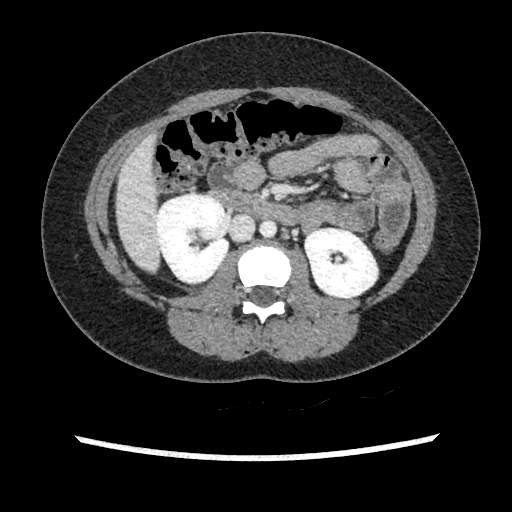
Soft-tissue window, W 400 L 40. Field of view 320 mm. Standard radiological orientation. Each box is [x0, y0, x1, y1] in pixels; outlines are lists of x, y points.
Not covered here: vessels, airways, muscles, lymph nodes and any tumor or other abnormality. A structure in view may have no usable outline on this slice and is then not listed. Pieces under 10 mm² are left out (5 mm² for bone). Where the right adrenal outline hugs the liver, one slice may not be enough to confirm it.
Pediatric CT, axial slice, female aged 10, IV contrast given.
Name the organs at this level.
Vertebral canal, liver, duodenum, small bowel, large bowel, right kidney and left kidney.
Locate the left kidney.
Outline 327,227 340,228 353,233 371,251 377,262 378,278 371,286 354,297 341,298 329,295 314,282 304,249 304,239 310,232.
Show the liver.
Outline 154,133 152,172 157,195 154,234 159,262 157,270 151,273 140,268 122,244 116,219 116,198 122,165 139,143.
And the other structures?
- Vertebral canal: [249, 286, 276, 307]
- Duodenum: outline 214,190 234,190 275,204 290,206 298,211 298,222 295,225 284,225 273,219 258,221 249,213 224,207 217,199 208,193 209,191
- Small bowel: outline 354,132 377,137 399,163 411,185 409,222 401,237 390,235 377,225 368,231 358,232 324,223 303,233 298,205 323,197 340,201 366,197 340,185 330,160 300,173 270,177 251,191 213,189 208,185 207,171 214,162 250,161 265,165 279,152 300,149 324,138
- Large bowel: outline 270,97 329,108 344,117 343,128 333,135 304,139 292,147 279,146 269,153 261,152 255,160 213,158 205,173 190,186 167,193 157,191 154,150 159,132 168,123 204,109 223,112 246,99 265,100; [372, 231, 399, 253]
- Right kidney: outline 187,194 204,194 221,205 223,218 219,234 228,242 227,251 215,272 205,281 196,284 184,283 176,277 162,256 156,231 156,216 161,205 171,198
- Bone: [238, 246, 291, 287]; outline 247,301 262,308 266,308 280,301 283,303 284,311 281,314 272,313 262,321 255,312 244,313 244,302
- Body surface (skin): outline 238,32 308,36 340,46 368,60 399,82 438,120 456,146 469,174 477,201 480,237 475,268 467,288 450,313 423,340 365,371 310,383 273,379 201,383 157,375 117,359 94,343 66,312 50,284 42,251 44,193 56,157 74,126 103,94 143,64 180,46